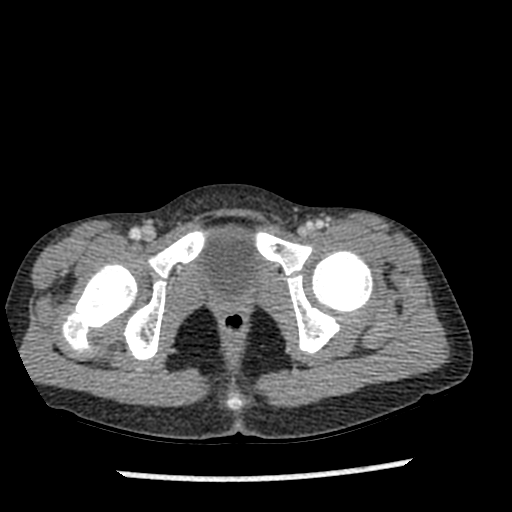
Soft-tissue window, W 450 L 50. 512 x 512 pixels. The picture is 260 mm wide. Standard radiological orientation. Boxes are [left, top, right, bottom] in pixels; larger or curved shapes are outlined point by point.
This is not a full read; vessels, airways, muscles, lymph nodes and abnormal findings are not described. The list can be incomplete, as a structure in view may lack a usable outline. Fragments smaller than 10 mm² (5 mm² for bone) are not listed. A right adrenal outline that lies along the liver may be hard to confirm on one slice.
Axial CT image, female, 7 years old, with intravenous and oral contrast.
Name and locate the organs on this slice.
Right proximal femur: outline 111,264 121,266 130,273 137,288 135,300 130,307 101,326 89,327 85,331 86,345 75,349 63,333 64,322 67,316 75,311 75,307 92,276 99,269; 8.6 cm²
Urinary bladder: outline 220,227 244,229 250,233 252,238 254,275 246,290 234,299 223,299 214,292 204,273 200,259 207,236; 8.3 cm²
Rectum: outline 228,308 241,310 247,316 243,333 240,339 235,344 233,344 227,338 220,322 221,313; 1.9 cm²
Left femoral head: outline 338,252 350,252 359,257 366,263 371,274 372,287 369,297 361,306 350,311 337,310 323,304 317,299 312,289 312,277 318,263 327,256; 7.4 cm²
Other bones: outline 160,280 165,282 165,299 157,350 150,358 138,359 132,354 126,341 124,335 125,328 128,320 139,309 150,302 154,290 153,286; outline 194,231 201,232 204,237 203,245 198,254 192,260 186,263 177,261 169,269 167,276 162,277 152,267 149,260 180,238; outline 260,232 268,233 287,242 298,244 301,246 309,246 311,248 311,252 299,270 295,270 287,275 283,266 279,262 267,259 257,248 256,235; outline 299,275 302,277 302,288 310,305 334,318 335,322 339,325 339,329 313,353 304,351 299,347 297,320 287,280 288,278
Skin surface: outline 213,184 246,184 301,204 367,210 411,230 433,254 465,320 472,350 466,376 448,389 382,417 332,433 298,439 226,437 184,440 152,437 94,423 50,404 24,364 7,312 12,282 28,251 46,233 67,222 99,214 150,210 190,190